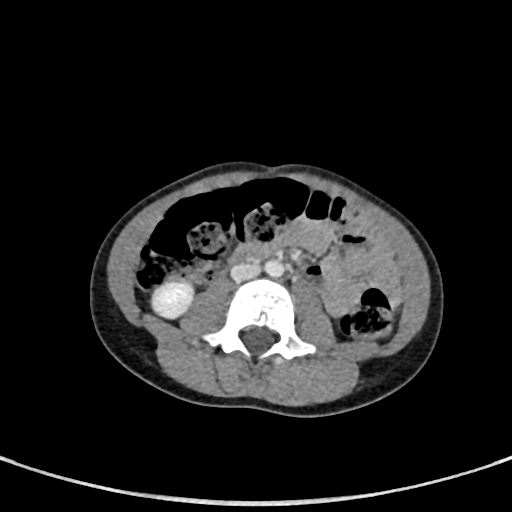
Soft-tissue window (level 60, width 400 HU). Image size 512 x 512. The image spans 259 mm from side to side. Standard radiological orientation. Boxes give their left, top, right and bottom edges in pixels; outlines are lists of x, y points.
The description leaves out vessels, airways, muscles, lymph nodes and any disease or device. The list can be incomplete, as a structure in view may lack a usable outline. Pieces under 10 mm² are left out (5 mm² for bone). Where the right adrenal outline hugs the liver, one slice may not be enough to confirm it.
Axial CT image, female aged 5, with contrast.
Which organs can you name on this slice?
Small intestine, large intestine and right kidney.
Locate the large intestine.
Outline (276, 174) (304, 182) (309, 186) (310, 194) (303, 213) (272, 241) (262, 245) (236, 244) (222, 272) (206, 286) (187, 279) (171, 278) (150, 293) (139, 289) (132, 276) (136, 255) (151, 228) (173, 201) (194, 192); left=336, top=285, right=395, bottom=340.
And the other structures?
Small intestine: outline (314, 188) (351, 200) (382, 228) (393, 247) (401, 273) (402, 299) (398, 307) (391, 303) (378, 284) (371, 283) (359, 292) (351, 305) (332, 317) (316, 288) (298, 271) (318, 258) (298, 246) (281, 248) (262, 258) (243, 258) (236, 263) (228, 263) (238, 245) (263, 247) (273, 243) (305, 213)
Right kidney: left=151, top=281, right=194, bottom=319
Skeleton: outline (255, 280) (274, 282) (287, 291) (293, 307) (294, 331) (303, 342) (314, 348) (312, 352) (290, 358) (279, 353) (268, 354) (267, 352) (281, 336) (276, 330) (264, 324) (246, 325) (238, 331) (238, 337) (245, 351) (238, 349) (227, 352) (219, 344) (213, 345) (207, 340) (208, 335) (218, 332) (225, 325) (230, 305) (237, 291) (243, 285)
Outer skin contour: outline (224, 162) (252, 162) (274, 167) (305, 164) (325, 168) (379, 196) (419, 230) (439, 267) (443, 311) (435, 345) (424, 365) (407, 383) (382, 399) (357, 409) (319, 417) (295, 417) (184, 401) (140, 379) (111, 355) (96, 331) (90, 310) (91, 273) (104, 238) (120, 217) (146, 196) (198, 170)